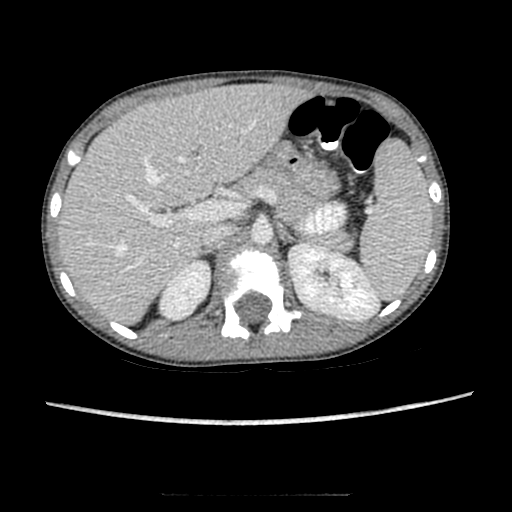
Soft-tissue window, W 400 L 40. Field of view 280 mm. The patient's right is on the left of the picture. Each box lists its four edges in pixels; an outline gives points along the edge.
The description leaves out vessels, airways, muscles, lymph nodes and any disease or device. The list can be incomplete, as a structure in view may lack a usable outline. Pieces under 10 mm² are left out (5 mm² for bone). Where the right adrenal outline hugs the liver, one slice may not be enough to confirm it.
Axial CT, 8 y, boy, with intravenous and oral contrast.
On this slice:
| Structure | Location |
|---|---|
| Spinal canal | left=236, top=294, right=271, bottom=322 |
| Liver | outline (246, 84) (278, 84) (315, 95) (290, 112) (273, 146) (249, 170) (201, 204) (178, 213) (194, 225) (208, 247) (170, 276) (135, 322) (127, 323) (111, 317) (82, 291) (64, 257) (61, 213) (71, 176) (94, 138) (128, 112) (150, 102) (190, 92) |
| Spleen | outline (386, 138) (398, 139) (407, 145) (423, 172) (431, 210) (429, 242) (421, 263) (408, 288) (388, 300) (384, 300) (378, 291) (362, 264) (360, 254) (362, 231) (376, 198) (374, 155) |
| Stomach | outline (283, 140) (290, 142) (297, 148) (327, 164) (339, 178) (341, 185) (339, 191) (325, 199) (316, 198) (289, 176) (264, 165) (263, 160) |
| Pancreas | outline (257, 168) (273, 170) (311, 198) (320, 200) (300, 217) (298, 228) (301, 233) (292, 229) (277, 214) (275, 205) (278, 200) (278, 195) (272, 188) (263, 185) (248, 195) (243, 195) (236, 190) (235, 187) (238, 181) (247, 173); outline (341, 231) (349, 234) (355, 240) (353, 247) (349, 252) (339, 251) (303, 239) (306, 236) (320, 237) |
| Small intestine | left=302, top=201, right=348, bottom=233 |
| Large intestine | outline (319, 96) (341, 96) (362, 101) (392, 126) (391, 132) (373, 150) (369, 174) (352, 175) (294, 143) (287, 136) (286, 127) (293, 112) |
| Right kidney | left=159, top=260, right=210, bottom=320 |
| Left kidney | outline (300, 243) (321, 246) (353, 259) (377, 294) (379, 310) (365, 319) (349, 321) (316, 313) (304, 305) (295, 291) (288, 267) (288, 253) (293, 246) |
| Bones | left=50, top=193, right=61, bottom=216; left=60, top=273, right=74, bottom=295; left=68, top=151, right=80, bottom=164; left=111, top=322, right=136, bottom=338; outline (245, 250) (265, 253) (275, 263) (278, 275) (277, 283) (283, 289) (284, 311) (286, 313) (295, 311) (301, 313) (299, 317) (293, 317) (290, 320) (288, 331) (285, 332) (280, 329) (265, 333) (265, 328) (271, 323) (268, 314) (271, 311) (272, 302) (265, 294) (250, 288) (236, 300) (230, 302) (238, 316) (239, 324) (248, 332) (247, 337) (231, 337) (229, 335) (225, 337) (222, 335) (221, 331) (225, 323) (225, 304) (238, 289) (238, 282) (241, 281) (239, 278) (242, 276) (242, 268) (240, 266) (238, 268) (233, 267) (231, 262); left=380, top=300, right=399, bottom=316; left=425, top=250, right=435, bottom=272; left=429, top=182, right=440, bottom=202 |
| Skin surface | outline (228, 70) (287, 70) (372, 86) (402, 103) (421, 124) (435, 149) (449, 198) (449, 241) (443, 269) (432, 290) (407, 318) (355, 351) (326, 360) (294, 363) (220, 367) (176, 367) (155, 363) (125, 353) (88, 330) (66, 309) (50, 282) (42, 248) (42, 206) (54, 165) (74, 131) (108, 99) (134, 86) (174, 76) |